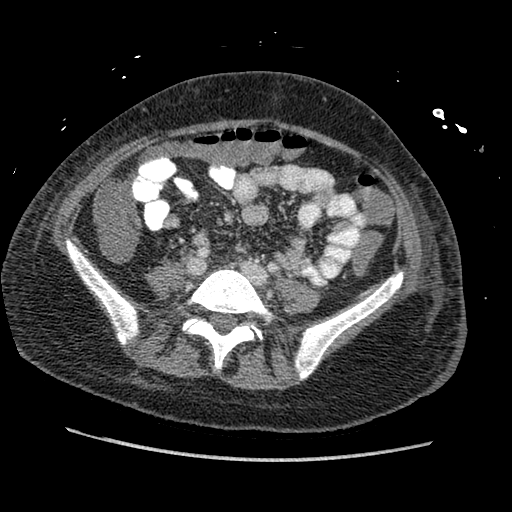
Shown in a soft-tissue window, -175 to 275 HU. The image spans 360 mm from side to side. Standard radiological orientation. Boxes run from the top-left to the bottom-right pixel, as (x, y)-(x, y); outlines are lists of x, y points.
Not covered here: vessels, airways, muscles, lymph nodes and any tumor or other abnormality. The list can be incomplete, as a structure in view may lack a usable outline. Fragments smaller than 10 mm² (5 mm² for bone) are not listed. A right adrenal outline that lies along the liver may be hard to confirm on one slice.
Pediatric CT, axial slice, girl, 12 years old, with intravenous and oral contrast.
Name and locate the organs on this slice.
Small intestine at outline (161, 159) (171, 159) (175, 162) (176, 169) (174, 174) (194, 185) (199, 194) (199, 200) (196, 202) (190, 201) (173, 182) (170, 180) (166, 181) (159, 194) (170, 204) (171, 210) (179, 217) (180, 223) (174, 229) (151, 230) (146, 224) (146, 207) (137, 200) (134, 194) (133, 179) (139, 166); (191, 232)-(208, 246); outline (287, 163) (330, 173) (336, 182) (335, 190) (348, 192) (366, 220) (366, 229) (347, 261) (324, 288) (307, 278) (291, 276) (273, 254) (277, 248) (286, 245) (289, 237) (300, 234) (306, 242) (306, 256) (315, 261) (323, 254) (331, 232) (328, 221) (322, 219) (312, 228) (303, 227) (298, 223) (302, 197) (282, 190) (261, 189) (259, 195) (269, 208) (269, 216) (263, 226) (254, 227) (245, 221) (232, 195) (207, 171) (209, 165) (248, 172) (254, 167) (267, 168). The large intestine is at outline (120, 170) (129, 176) (136, 209) (142, 223) (142, 231) (133, 255) (124, 261) (113, 262) (104, 255) (101, 249) (92, 222) (91, 210) (98, 186) (107, 177); outline (236, 127) (281, 128) (312, 138) (317, 141) (318, 147) (307, 159) (281, 160) (269, 165) (255, 163) (229, 167) (198, 159) (188, 153) (161, 156) (147, 161) (141, 159) (142, 154) (154, 146) (188, 139) (205, 132); outline (359, 170) (367, 170) (382, 182) (391, 195) (395, 214) (389, 230) (367, 269) (360, 277) (357, 277) (352, 270) (352, 259) (357, 246) (368, 230) (368, 219) (349, 186) (351, 177). Skeleton: outline (68, 240) (98, 274) (132, 306) (135, 311) (134, 315) (137, 330) (135, 335) (126, 339) (124, 343) (120, 341) (118, 337) (119, 330) (111, 319) (105, 305) (83, 279) (80, 273) (81, 271) (76, 267) (70, 257) (67, 248); outline (192, 318) (210, 324) (220, 335) (228, 334) (237, 326) (253, 325) (261, 332) (262, 337) (260, 339) (256, 332) (252, 329) (253, 338) (237, 343) (224, 356) (221, 361) (221, 366) (217, 368) (215, 366) (213, 348) (209, 340) (202, 335) (190, 333) (186, 329) (184, 330) (182, 328) (183, 325); (190, 270)-(269, 316); outline (400, 272) (402, 273) (402, 279) (399, 287) (374, 310) (335, 337) (324, 350) (313, 369) (305, 377) (301, 378) (296, 366) (296, 360) (306, 330) (362, 302) (388, 279). Outer skin contour: outline (253, 70) (315, 78) (344, 90) (370, 107) (426, 173) (447, 210) (455, 232) (466, 320) (465, 343) (455, 370) (440, 387) (411, 405) (350, 429) (304, 434) (221, 431) (157, 419) (111, 403) (53, 378) (32, 365) (18, 348) (1, 295) (1, 261) (16, 226) (37, 192) (71, 152) (124, 111) (174, 84) (210, 74).